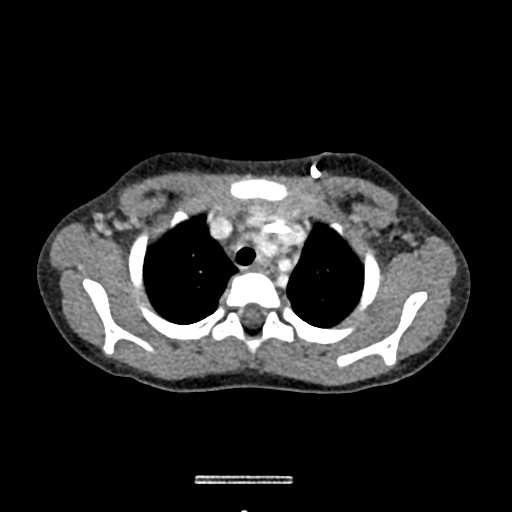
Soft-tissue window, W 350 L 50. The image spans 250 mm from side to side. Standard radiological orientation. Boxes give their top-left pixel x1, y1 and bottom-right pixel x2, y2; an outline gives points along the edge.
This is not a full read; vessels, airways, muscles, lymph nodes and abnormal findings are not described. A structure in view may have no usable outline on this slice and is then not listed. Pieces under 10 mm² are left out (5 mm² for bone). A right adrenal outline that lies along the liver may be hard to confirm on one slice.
Pediatric CT, axial slice, male, 3 years old, contrast given.
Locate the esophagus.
At x1=249 y1=259 x2=275 y2=273.
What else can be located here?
Right lung: outline [199, 213, 206, 215, 211, 236, 228, 254, 235, 255, 238, 270, 230, 278, 211, 314, 193, 323, 174, 323, 161, 316, 148, 299, 143, 282, 144, 258, 154, 240]
Vertebral canal: outline [248, 303, 255, 303, 265, 311, 265, 319, 263, 323, 259, 327, 254, 329, 247, 327, 240, 320, 241, 310]
Left lung: outline [317, 226, 332, 230, 341, 239, 359, 264, 362, 275, 361, 290, 353, 306, 346, 315, 327, 326, 313, 325, 303, 319, 294, 310, 288, 296, 290, 279]
Bone: outline [85, 280, 92, 280, 102, 287, 107, 297, 109, 312, 114, 323, 126, 332, 147, 343, 149, 346, 148, 349, 130, 339, 120, 338, 115, 342, 112, 351, 107, 352, 105, 350, 104, 345, 106, 339, 106, 332, 104, 324, 96, 310, 92, 299, 84, 287]; outline [142, 237, 146, 239, 145, 251, 141, 264, 141, 278, 139, 283, 136, 284, 132, 280, 130, 274, 130, 255, 134, 244, 138, 239]; outline [143, 310, 147, 310, 167, 322, 182, 326, 193, 324, 203, 320, 218, 310, 221, 310, 223, 313, 221, 317, 213, 323, 204, 335, 196, 338, 181, 339, 170, 337, 159, 331, 148, 321, 143, 313]; x1=172 y1=212 x2=186 y2=223; outline [230, 314, 234, 314, 237, 317, 241, 326, 243, 334, 242, 337, 228, 335, 220, 339, 216, 338, 212, 333, 214, 328, 222, 323]; outline [248, 273, 261, 274, 271, 282, 279, 302, 277, 306, 270, 308, 252, 301, 243, 305, 229, 304, 228, 297, 234, 279, 238, 276]; outline [245, 180, 265, 180, 274, 182, 281, 185, 285, 189, 285, 194, 280, 199, 235, 196, 232, 193, 232, 186, 237, 182]; x1=249 y1=340 x2=258 y2=347; outline [271, 312, 273, 312, 283, 324, 292, 329, 293, 336, 290, 340, 280, 339, 276, 337, 265, 338, 263, 336, 264, 324, 268, 315]; outline [287, 309, 289, 309, 307, 324, 316, 328, 349, 331, 345, 336, 333, 342, 319, 343, 309, 341, 301, 337, 298, 334, 296, 328, 285, 318, 284, 312]; x1=333 y1=224 x2=341 y2=230; outline [417, 292, 425, 293, 426, 298, 418, 308, 409, 325, 399, 337, 395, 351, 395, 359, 391, 364, 388, 364, 378, 353, 365, 355, 344, 365, 338, 363, 338, 359, 341, 356, 366, 348, 390, 336, 397, 329, 400, 323, 402, 311, 406, 301, 411, 295]; outline [368, 256, 370, 256, 377, 265, 379, 272, 379, 281, 375, 295, 369, 303, 363, 305, 362, 297, 366, 276, 366, 258]
Body surface (skin): outline [173, 151, 255, 160, 350, 152, 382, 166, 449, 231, 467, 264, 469, 297, 463, 316, 447, 344, 411, 375, 386, 385, 350, 393, 298, 393, 266, 388, 229, 388, 193, 393, 167, 391, 114, 375, 87, 361, 60, 334, 44, 304, 38, 285, 38, 260, 44, 243, 67, 214, 105, 190, 136, 163, 154, 154]